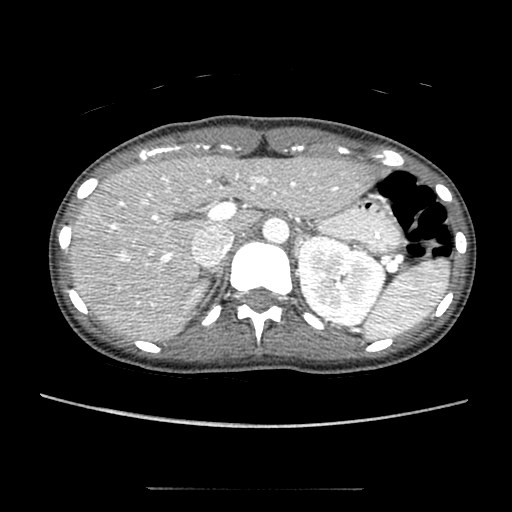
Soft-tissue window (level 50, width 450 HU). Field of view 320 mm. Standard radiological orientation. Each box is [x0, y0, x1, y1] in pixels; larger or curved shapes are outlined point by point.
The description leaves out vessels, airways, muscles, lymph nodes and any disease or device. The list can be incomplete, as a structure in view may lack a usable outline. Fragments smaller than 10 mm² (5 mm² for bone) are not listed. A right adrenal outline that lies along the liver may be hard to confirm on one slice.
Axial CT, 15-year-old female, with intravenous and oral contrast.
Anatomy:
The spinal canal is at [246, 287, 276, 312]. The liver is at outline 196,156 321,156 378,164 382,168 373,183 357,198 328,215 302,217 282,209 265,207 263,215 240,232 215,222 202,225 189,241 189,250 199,273 183,296 180,331 158,340 127,337 98,319 76,291 68,253 77,217 96,187 114,172 147,162. Spleen at outline 437,258 445,258 448,261 449,278 445,292 434,309 418,323 397,335 366,339 362,329 364,322 384,288 412,266. The stomach is at outline 370,197 376,198 382,204 401,231 403,244 400,250 379,254 358,244 345,243 315,231 314,220 329,217 357,200. Large intestine: outline 396,167 415,172 438,194 447,210 453,231 454,249 450,256 437,255 413,262 405,258 403,251 406,235 380,193 372,189 389,170. Right kidney at outline 202,278 210,279 212,282 211,285 199,303 192,309 188,310 185,307 186,297 192,287. Left kidney at outline 314,236 328,238 357,250 374,259 384,270 377,296 364,318 356,325 343,325 320,316 304,297 298,256 305,240. Bones: [59, 226, 71, 248]; [69, 290, 87, 312]; [78, 178, 97, 197]; [136, 341, 158, 352]; [140, 148, 171, 159]; [202, 306, 220, 325]; outline 250,242 272,244 285,253 289,261 291,279 291,288 287,293 281,295 263,286 241,292 233,286 231,277 234,259 241,248; outline 243,305 248,306 258,313 264,312 271,307 276,306 281,310 279,320 275,321 268,318 263,324 260,336 257,337 252,320 248,317 240,318 238,316 238,308; [304, 313, 323, 329]; [339, 148, 346, 153]; [367, 338, 391, 351]; [379, 150, 402, 165]; [435, 294, 452, 315]; [436, 184, 451, 201]; [456, 233, 465, 252]. Skin surface: outline 220,115 298,116 340,122 391,138 434,164 460,194 475,236 473,282 461,312 448,331 432,346 400,363 369,371 331,374 286,369 207,374 151,371 115,361 83,340 68,323 56,301 48,263 52,223 67,191 102,155 139,134 165,124.